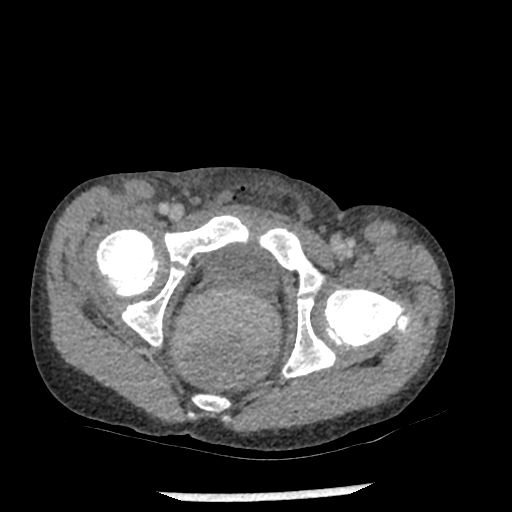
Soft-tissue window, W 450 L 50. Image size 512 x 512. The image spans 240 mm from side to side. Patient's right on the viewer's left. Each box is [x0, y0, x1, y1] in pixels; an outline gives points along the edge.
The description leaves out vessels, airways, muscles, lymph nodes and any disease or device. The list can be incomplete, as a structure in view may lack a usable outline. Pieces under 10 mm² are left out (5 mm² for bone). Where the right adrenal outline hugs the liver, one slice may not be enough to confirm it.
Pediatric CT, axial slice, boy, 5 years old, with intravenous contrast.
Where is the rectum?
Outline 224,286 242,288 262,297 276,310 281,321 280,346 269,371 248,387 231,392 193,385 179,373 171,356 173,327 185,304 201,292.
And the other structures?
- Right femoral head: outline 121,230 134,230 144,234 151,243 152,258 157,264 151,284 146,289 130,295 116,292 116,288 109,282 109,276 101,271 97,259 98,248 102,240 109,234
- Urinary bladder: outline 235,243 258,246 273,257 278,271 278,279 273,287 264,290 239,281 211,279 206,276 207,267 212,256 219,249
- Left proximal femur: outline 340,290 364,290 396,304 399,307 399,312 394,319 394,324 364,343 350,344 343,340 339,344 326,330 331,326 326,315 326,307 330,296; [398, 316, 407, 330]
- Other bones: outline 172,267 177,270 182,270 184,274 173,289 165,305 161,320 161,342 158,345 153,345 130,326 122,318 122,314 129,305 140,301 152,300 158,295 165,286; outline 226,215 237,218 245,226 248,231 248,236 245,241 232,241 216,249 196,252 191,256 186,265 177,260 172,261 170,259 170,253 164,240 167,233 188,232 201,227 214,217; [193, 395, 229, 411]; outline 275,228 285,229 288,232 291,232 298,239 305,258 323,277 320,285 314,292 311,291 298,295 300,288 299,272 296,269 291,270 284,267 268,249 260,244 260,237; outline 309,297 313,300 309,316 313,333 333,352 335,359 328,367 320,368 302,375 286,377 282,371 292,354 296,342 298,325 297,300 299,298 305,299
- Skin surface: outline 204,167 251,167 279,172 314,186 341,204 382,205 400,210 417,220 434,237 445,255 453,280 451,332 436,371 399,413 316,447 260,452 186,437 148,435 95,421 72,411 50,391 39,372 32,349 30,292 40,240 56,207 76,187 99,176